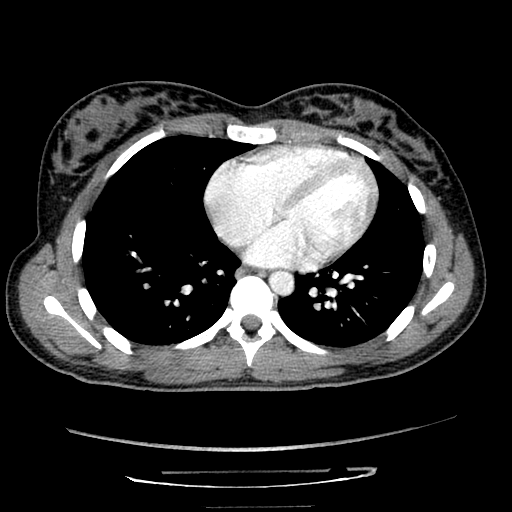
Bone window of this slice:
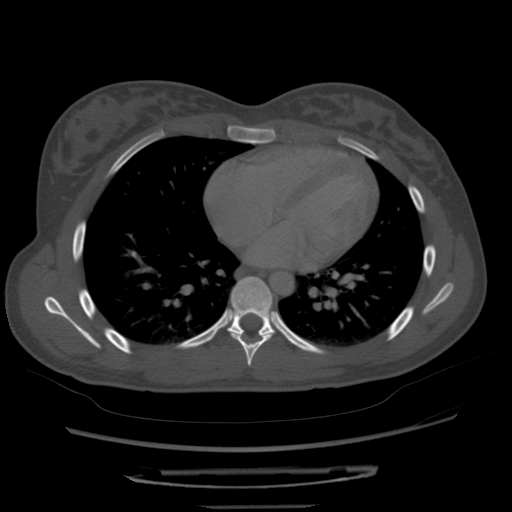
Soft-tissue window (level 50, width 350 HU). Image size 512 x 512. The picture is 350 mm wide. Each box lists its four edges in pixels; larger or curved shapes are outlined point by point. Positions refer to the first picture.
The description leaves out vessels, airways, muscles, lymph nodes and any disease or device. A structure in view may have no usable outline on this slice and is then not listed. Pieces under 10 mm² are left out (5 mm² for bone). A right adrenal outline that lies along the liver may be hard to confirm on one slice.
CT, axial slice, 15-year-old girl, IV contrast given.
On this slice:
- Vertebral canal: left=242, top=313, right=259, bottom=329
- Right lung: outline (175, 136) (230, 140) (249, 145) (248, 149) (223, 160) (211, 172) (201, 196) (205, 217) (215, 237) (238, 260) (238, 265) (233, 270) (234, 283) (229, 288) (225, 307) (208, 327) (185, 338) (174, 336) (160, 343) (145, 343) (121, 333) (96, 306) (84, 271) (86, 226) (98, 199) (116, 173) (142, 149) with a hole (126, 248) (136, 250) (144, 262) (161, 275) (133, 274) (130, 271) (139, 265) (122, 255) with a hole (202, 259) (210, 261) (203, 268) (196, 263) with a hole (219, 267) (226, 272) (224, 278) (215, 274) with a hole (201, 276) (208, 279) (204, 286) (199, 280) with a hole (144, 281) (152, 285) (149, 290) (143, 290) (139, 285) with a hole (183, 283) (194, 287) (189, 296) (176, 293) with a hole (177, 296) (182, 302) (178, 308) (171, 305) (165, 308) (161, 304) (165, 297) with a hole (188, 312) (192, 318) (185, 322) (183, 319)
- Left lung: outline (370, 161) (380, 164) (405, 187) (417, 213) (423, 241) (417, 284) (393, 320) (366, 339) (355, 339) (346, 344) (337, 340) (303, 337) (287, 325) (278, 308) (278, 303) (298, 288) (298, 276) (319, 278) (324, 274) (335, 281) (335, 286) (307, 287) (307, 295) (313, 299) (311, 306) (317, 312) (322, 309) (336, 312) (339, 307) (337, 298) (343, 290) (341, 287) (353, 291) (358, 282) (367, 280) (364, 273) (346, 271) (341, 274) (334, 265) (364, 237) (378, 210) (380, 187) with a hole (348, 302) (360, 313) (368, 328) (355, 316)
- Heart: outline (302, 143) (333, 146) (361, 159) (376, 183) (373, 214) (360, 236) (323, 265) (311, 269) (257, 265) (231, 249) (214, 229) (205, 206) (207, 186) (215, 172) (237, 156) (271, 146)
- Esophagus: left=235, top=265, right=252, bottom=276
- Right breast: outline (133, 86) (197, 92) (216, 106) (203, 113) (166, 118) (142, 128) (112, 149) (74, 186) (62, 193) (53, 193) (48, 186) (47, 170) (63, 119) (97, 94)
- Left breast: outline (342, 91) (358, 94) (392, 108) (404, 129) (425, 137) (441, 160) (452, 184) (451, 190) (429, 185) (402, 155) (377, 139) (346, 127) (324, 125) (314, 119) (287, 116) (281, 112) (281, 105) (287, 100) (313, 92)
- Bone: outline (47, 296) (53, 296) (59, 302) (64, 311) (78, 325) (88, 332) (100, 345) (100, 347) (98, 348) (90, 343) (65, 318) (60, 315) (51, 314) (48, 312) (43, 303) (44, 299); left=72, top=221, right=85, bottom=261; left=78, top=289, right=95, bottom=319; outline (107, 327) (113, 329) (127, 340) (129, 343) (129, 349) (131, 353) (128, 354) (123, 352) (107, 339) (104, 335) (104, 328); outline (160, 130) (163, 131) (164, 134) (162, 136) (136, 151) (117, 170) (107, 176) (108, 171) (114, 162) (128, 148) (142, 138) (155, 132) (158, 132); outline (247, 276) (259, 278) (268, 287) (273, 294) (270, 308) (277, 312) (283, 323) (297, 336) (323, 350) (324, 353) (319, 354) (299, 348) (273, 324) (274, 333) (257, 349) (248, 365) (241, 344) (227, 330) (230, 322) (221, 327) (211, 339) (198, 346) (184, 349) (176, 347) (210, 328) (227, 309) (232, 310) (230, 300) (232, 290) (240, 279) with a hole (249, 313) (255, 314) (262, 321) (262, 326) (258, 330) (261, 338) (254, 342) (246, 342) (242, 339) (244, 331) (239, 325) (240, 319); left=228, top=125, right=275, bottom=143; outline (339, 136) (343, 138) (349, 138) (364, 145) (377, 155) (379, 159) (369, 157) (339, 142); outline (409, 306) (413, 307) (413, 314) (411, 319) (394, 338) (389, 340) (387, 338) (387, 331) (389, 327) (402, 311); outline (410, 184) (416, 187) (422, 195) (424, 200) (425, 211) (419, 211) (414, 204) (408, 189); outline (447, 282) (453, 284) (453, 289) (451, 293) (444, 301) (438, 304) (427, 313) (423, 314) (423, 309) (442, 286); left=423, top=244, right=436, bottom=276
- Body surface (skin): outline (140, 80) (187, 84) (248, 106) (262, 104) (304, 86) (341, 82) (369, 88) (398, 104) (441, 146) (467, 197) (481, 244) (486, 279) (483, 302) (472, 324) (442, 352) (404, 373) (350, 385) (298, 391) (166, 392) (130, 389) (83, 382) (39, 361) (14, 335) (6, 310) (4, 289) (12, 262) (36, 231) (38, 176) (46, 141) (58, 119) (79, 99) (105, 86)